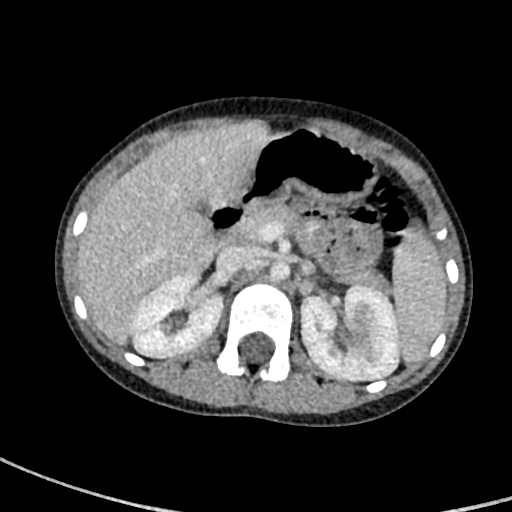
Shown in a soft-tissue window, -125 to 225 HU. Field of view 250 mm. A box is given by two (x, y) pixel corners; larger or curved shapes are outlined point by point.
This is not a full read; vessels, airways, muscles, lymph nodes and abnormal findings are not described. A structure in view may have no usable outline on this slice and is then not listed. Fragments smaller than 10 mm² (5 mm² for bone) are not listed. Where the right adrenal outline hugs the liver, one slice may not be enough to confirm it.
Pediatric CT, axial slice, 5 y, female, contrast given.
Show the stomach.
Outline (299, 126) (308, 126) (333, 136) (372, 159) (377, 166) (377, 175) (367, 194) (355, 201) (337, 202) (294, 188) (282, 201) (251, 208) (238, 204) (235, 196) (248, 182) (260, 147) (270, 138).
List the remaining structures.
- Vertebral canal: (240, 332)-(270, 362)
- Liver: outline (250, 122) (263, 123) (271, 134) (257, 148) (246, 182) (230, 200) (212, 205) (206, 195) (199, 194) (191, 203) (192, 210) (207, 221) (211, 249) (209, 263) (200, 272) (172, 275) (147, 291) (131, 314) (126, 341) (119, 343) (111, 339) (92, 317) (78, 280) (80, 241) (96, 206) (122, 175) (164, 144) (201, 130)
- Gallbladder: (193, 196)-(210, 215)
- Spleen: outline (415, 219) (419, 220) (427, 232) (441, 262) (445, 295) (441, 322) (427, 352) (421, 359) (409, 363) (404, 359) (401, 349) (393, 265) (396, 252)
- Pancreas: outline (271, 204) (283, 204) (291, 209) (295, 222) (295, 229) (293, 233) (290, 233) (281, 221) (272, 220) (262, 227) (260, 231) (260, 240) (239, 239) (232, 236) (233, 231) (250, 217) (251, 212) (254, 209); outline (369, 270) (378, 272) (387, 281) (392, 290) (391, 295) (388, 295) (380, 289) (366, 283) (352, 284) (339, 280) (339, 278) (344, 276)
- Duodenum: outline (225, 202) (235, 204) (245, 209) (248, 212) (248, 216) (232, 230) (227, 242) (218, 251) (214, 252) (212, 248) (212, 239) (208, 217) (213, 208)
- Small bowel: outline (296, 193) (333, 204) (364, 202) (371, 205) (377, 211) (382, 232) (381, 252) (377, 261) (353, 273) (336, 277) (327, 274) (314, 258) (304, 254) (299, 247) (291, 202)
- Large bowel: (373, 174)-(410, 250)
- Right kidney: outline (182, 275) (195, 275) (199, 280) (187, 290) (183, 304) (169, 310) (157, 327) (166, 333) (179, 329) (200, 303) (219, 292) (222, 308) (214, 330) (200, 344) (182, 353) (161, 358) (140, 353) (134, 346) (131, 331) (136, 308) (157, 286)
- Left kidney: outline (357, 285) (380, 291) (390, 302) (395, 315) (399, 357) (395, 368) (379, 379) (353, 381) (326, 373) (314, 362) (302, 338) (302, 303) (308, 297) (318, 296) (335, 311) (333, 343) (345, 352) (353, 337) (345, 322) (345, 296) (351, 287)
- Bone: (73, 212)-(86, 234); (74, 296)-(86, 318); (125, 353)-(143, 365); outline (256, 284) (266, 284) (275, 288) (286, 297) (290, 305) (288, 370) (287, 375) (281, 380) (264, 379) (260, 374) (263, 370) (268, 372) (276, 347) (274, 340) (260, 330) (246, 333) (238, 340) (237, 366) (243, 369) (242, 373) (231, 375) (222, 372) (218, 367) (217, 361) (226, 346) (234, 299) (242, 290); (367, 381)-(385, 392); (430, 334)-(445, 356); (446, 260)-(458, 282)
- Body surface (skin): outline (238, 95) (322, 100) (359, 110) (385, 122) (422, 151) (457, 212) (469, 247) (473, 279) (465, 333) (438, 377) (410, 402) (387, 415) (353, 425) (313, 427) (252, 417) (198, 415) (171, 409) (139, 397) (109, 378) (85, 353) (64, 317) (54, 274) (55, 244) (62, 213) (81, 178) (111, 147) (149, 119) (193, 102)